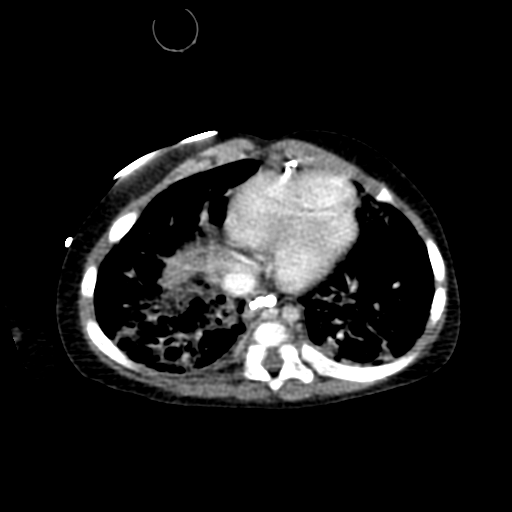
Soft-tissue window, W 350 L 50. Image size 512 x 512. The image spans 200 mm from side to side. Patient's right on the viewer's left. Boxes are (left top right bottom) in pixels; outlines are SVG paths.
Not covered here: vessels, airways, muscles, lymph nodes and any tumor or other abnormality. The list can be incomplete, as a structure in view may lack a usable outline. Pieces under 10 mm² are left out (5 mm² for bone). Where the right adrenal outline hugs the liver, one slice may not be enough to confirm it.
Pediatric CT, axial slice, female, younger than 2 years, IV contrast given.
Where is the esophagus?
At (245 293 289 311).
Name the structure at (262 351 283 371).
Spinal canal.
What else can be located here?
- Right lung: outline M241 160L255 162L256 168L219 193L210 187L206 190L193 214L192 227L175 236L169 251L154 253L159 267L151 283H146L133 265L121 271L125 277L121 289L128 298L121 307L127 316L111 335L107 334L100 325L94 303L98 274L106 257L159 194L181 180Z; (211 208 219 221)
- Left lung: (306 303 331 342); (346 335 377 361); outline M390 207L411 225L423 243L433 287L423 328L418 335H407L410 345L404 350L363 317L364 310L359 307L357 296L368 287L362 283L356 270L350 268L352 255L364 230L379 221L386 228L392 225Z with a hole M377 299L389 312L379 320L367 303Z; (355 322 364 332)
- Heart: outline M276 166H305L335 172L350 180L357 194L358 204L354 211L357 236L336 265L298 295L274 289L255 274L239 268L222 238L227 207L236 188L257 172Z
- Liver: (161 240 234 288)
- Bones: (82 267 95 296); outline M89 322H93L96 324L102 333L121 353L128 362V365L112 358L94 343L87 330V325Z; (109 213 135 240); outline M267 323L278 324L281 326L283 328L282 332L285 336L277 344L268 345L264 350V354L260 361V364L267 372L269 379H253L246 375L248 369L247 354L250 346L256 345L259 342L255 337L257 329L262 324Z; outline M284 345L292 346L296 350L297 357L300 363L311 372L312 378L310 381L305 382L298 377L291 376L283 379L281 381V384L276 389H274L270 385V382L277 379L280 375V372L284 364V359L282 357L280 349Z; outline M305 344L337 364L352 367H376L391 364L411 356V359L398 370L383 377L371 381H355L320 372L311 361L302 355V347Z; (377 189 390 199); (427 241 444 280); (431 288 445 321)
- Skin surface: outline M300 130L332 131L373 147L408 177L437 216L453 264L460 311L455 345L437 370L407 385L338 403L267 410L163 403L108 387L68 366L58 367L43 376L29 369L20 351V334L28 328L44 326L52 319L68 243L125 167L150 152L201 133L274 136Z